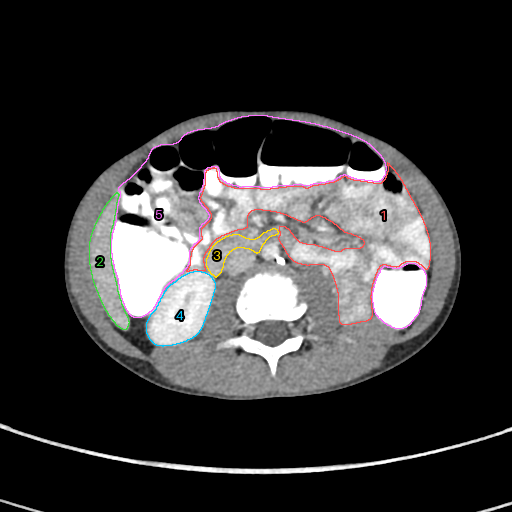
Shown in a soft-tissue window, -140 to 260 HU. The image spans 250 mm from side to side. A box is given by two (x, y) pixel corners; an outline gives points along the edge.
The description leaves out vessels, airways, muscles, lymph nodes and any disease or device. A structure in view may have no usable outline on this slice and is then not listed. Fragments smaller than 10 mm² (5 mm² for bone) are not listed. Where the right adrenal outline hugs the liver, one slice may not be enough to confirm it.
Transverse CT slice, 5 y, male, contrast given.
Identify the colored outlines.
1: small bowel
2: liver
3: duodenum
4: right kidney
5: large bowel
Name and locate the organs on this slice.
| Organ or tissue | Where |
|---|---|
| Liver | outline (116, 192) (119, 195) (110, 233) (110, 257) (119, 297) (129, 321) (126, 329) (117, 326) (105, 310) (94, 285) (89, 264) (89, 241) (92, 230) (102, 209) |
| Duodenum | outline (272, 228) (277, 229) (278, 233) (270, 236) (262, 245) (259, 252) (256, 253) (248, 248) (237, 247) (230, 251) (226, 256) (221, 272) (216, 277) (210, 273) (206, 266) (206, 258) (210, 249) (217, 241) (225, 236) (232, 234) (239, 234) (246, 238) (254, 239) (263, 232) |
| Small bowel | outline (387, 162) (402, 180) (423, 219) (430, 242) (430, 260) (427, 269) (415, 261) (406, 261) (396, 267) (381, 265) (371, 288) (370, 319) (341, 324) (338, 293) (329, 268) (323, 264) (306, 265) (293, 261) (278, 239) (279, 226) (285, 226) (300, 242) (335, 251) (363, 245) (362, 239) (344, 232) (319, 215) (302, 222) (275, 211) (252, 210) (247, 216) (247, 227) (222, 235) (211, 244) (203, 258) (205, 270) (186, 271) (191, 251) (202, 238) (201, 228) (211, 217) (200, 199) (206, 170) (216, 168) (219, 180) (235, 188) (307, 188) (333, 182) (343, 176) (380, 183) (388, 170) |
| Large bowel | outline (248, 115) (305, 121) (356, 136) (381, 155) (386, 166) (385, 175) (379, 181) (356, 179) (344, 174) (332, 181) (310, 185) (239, 187) (223, 181) (216, 166) (208, 167) (204, 171) (198, 198) (209, 217) (199, 228) (200, 237) (189, 251) (187, 267) (164, 288) (151, 311) (141, 317) (131, 316) (120, 295) (111, 253) (120, 196) (118, 187) (141, 166) (153, 147) (175, 143) (187, 132); outline (407, 263) (415, 263) (424, 270) (426, 286) (418, 314) (406, 327) (394, 328) (384, 323) (375, 314) (372, 291) (376, 277) (383, 266) (398, 268) |
| Right kidney | outline (193, 271) (205, 272) (215, 282) (213, 296) (201, 329) (195, 336) (180, 343) (163, 346) (154, 344) (146, 333) (146, 322) (150, 314) (156, 308) (166, 288) (181, 276) |
| Bone | outline (242, 336) (246, 336) (250, 339) (256, 340) (270, 347) (278, 346) (289, 338) (300, 336) (302, 339) (297, 349) (289, 351) (278, 358) (275, 372) (272, 373) (267, 360) (263, 356) (257, 353) (246, 351) (240, 345) (225, 344) (227, 341) (231, 339) (239, 338); outline (264, 273) (279, 274) (291, 280) (297, 290) (296, 304) (305, 304) (306, 306) (304, 312) (298, 318) (290, 321) (284, 319) (262, 319) (254, 323) (246, 323) (242, 319) (236, 308) (240, 293) (249, 280) (257, 274) |
| Body surface (skin) | outline (250, 110) (316, 114) (356, 128) (404, 154) (441, 195) (459, 240) (461, 271) (457, 293) (441, 328) (426, 345) (398, 365) (355, 385) (315, 395) (240, 401) (200, 397) (166, 389) (133, 373) (103, 351) (76, 316) (64, 279) (64, 250) (70, 223) (90, 185) (118, 159) (178, 124) (208, 114) |